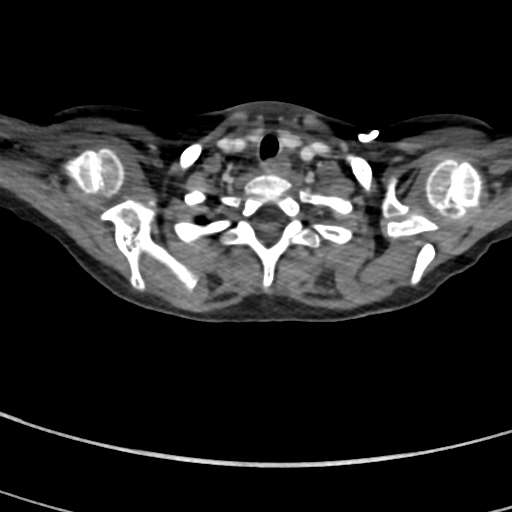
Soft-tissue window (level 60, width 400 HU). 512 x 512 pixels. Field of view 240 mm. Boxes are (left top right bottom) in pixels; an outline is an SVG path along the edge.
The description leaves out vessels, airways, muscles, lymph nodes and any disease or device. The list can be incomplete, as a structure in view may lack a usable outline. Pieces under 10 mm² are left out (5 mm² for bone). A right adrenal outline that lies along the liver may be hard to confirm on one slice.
Axial CT, girl, 4 years old, contrast given.
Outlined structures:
Spinal canal at (253 206 284 241). Esophagus at (266 154 291 175). The bones are at (68 149 123 197); outline M128 200L153 212L148 224L150 239L191 274L195 280L193 287L189 288L165 262L144 249H141L137 256V269L143 287L139 289L133 287L130 263L115 240V224L110 219L102 218L106 211Z; outline M217 221H227L229 223L225 228L219 231L203 233L188 242L183 240L178 235L175 229V226L182 222L191 223L200 227H206Z; (180 144 200 167); (185 190 204 205); (222 197 237 205); outline M294 220H297L300 223V228L303 231L310 230L315 235V240L318 243L315 246H311L308 244L293 242L290 238L284 250L277 257L273 265L272 279L266 286L263 282L264 264L258 253L248 243L225 244L222 241L223 236L227 232L236 228L238 224L243 221L251 227L255 238L266 249H269L281 239L286 227Z; outline M261 176H275L287 182L289 186L274 199H267L263 201L252 213L249 215H245L243 211L245 208L246 201L248 199L246 197V187L254 179Z; (278 198 298 216); outline M306 191L311 195L340 198L349 202L351 205V209L350 211L344 214L337 211L329 205L312 203L310 201H303L300 197V192Z; (315 225 351 243); (349 157 371 189); (383 182 407 217); (388 215 436 236); (412 244 434 282); (427 160 480 220). Skin surface: outline M1 100L40 115L81 105L113 104L170 116H187L247 102L278 101L304 106L365 127L433 113L470 116L495 126L510 127L511 236L425 299L386 313L327 322L230 323L198 321L160 313L115 295L88 274L53 238L1 210Z.